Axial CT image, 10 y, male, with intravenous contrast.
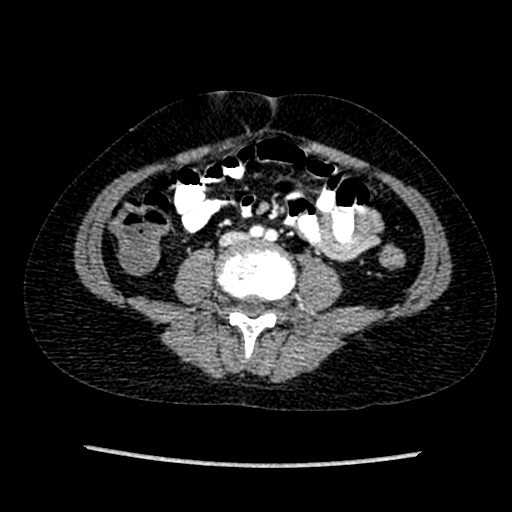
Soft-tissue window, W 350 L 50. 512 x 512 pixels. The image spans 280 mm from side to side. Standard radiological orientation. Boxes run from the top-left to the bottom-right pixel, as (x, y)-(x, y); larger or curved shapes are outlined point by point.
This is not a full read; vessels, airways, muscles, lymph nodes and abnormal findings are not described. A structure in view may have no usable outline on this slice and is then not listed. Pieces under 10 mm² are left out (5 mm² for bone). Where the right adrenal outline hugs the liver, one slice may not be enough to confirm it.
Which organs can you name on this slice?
Large bowel and small bowel.
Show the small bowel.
Outline (270, 135) (291, 140) (303, 147) (311, 158) (323, 159) (335, 165) (342, 175) (365, 181) (373, 193) (370, 205) (383, 223) (379, 232) (381, 241) (351, 261) (336, 261) (316, 250) (295, 230) (282, 225) (286, 216) (285, 197) (292, 193) (305, 193) (315, 202) (324, 181) (301, 167) (263, 160) (250, 161) (240, 180) (227, 176) (222, 182) (208, 183) (206, 189) (211, 196) (227, 197) (235, 203) (217, 209) (196, 229) (186, 228) (174, 196) (174, 173) (185, 164) (201, 173) (208, 165) (241, 146); (239, 194)-(255, 218).
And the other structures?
Large bowel: outline (153, 187) (163, 190) (171, 201) (169, 231) (160, 239) (160, 257) (153, 270) (145, 275) (135, 276) (128, 273) (120, 263) (118, 242) (108, 226) (108, 219) (121, 199) (137, 197); (379, 242)-(405, 269)
Bone: outline (267, 250) (276, 252) (285, 258) (293, 270) (294, 284) (287, 293) (280, 298) (267, 299) (256, 293) (238, 297) (224, 289) (218, 279) (224, 274) (223, 268) (227, 260) (237, 255) (246, 257) (249, 254) (257, 255); outline (233, 312) (242, 313) (250, 319) (256, 319) (267, 313) (272, 313) (276, 317) (276, 320) (271, 327) (264, 327) (255, 337) (253, 348) (249, 357) (246, 357) (245, 340) (241, 328) (236, 324) (233, 325) (230, 323) (229, 316)
Body surface (skin): outline (218, 90) (270, 95) (324, 94) (349, 100) (386, 120) (431, 160) (472, 216) (487, 248) (495, 278) (493, 333) (483, 357) (466, 377) (433, 395) (393, 405) (349, 411) (272, 411) (223, 405) (176, 405) (121, 397) (72, 379) (47, 358) (36, 343) (26, 319) (23, 283) (30, 250) (51, 208) (88, 164) (139, 121) (176, 100)